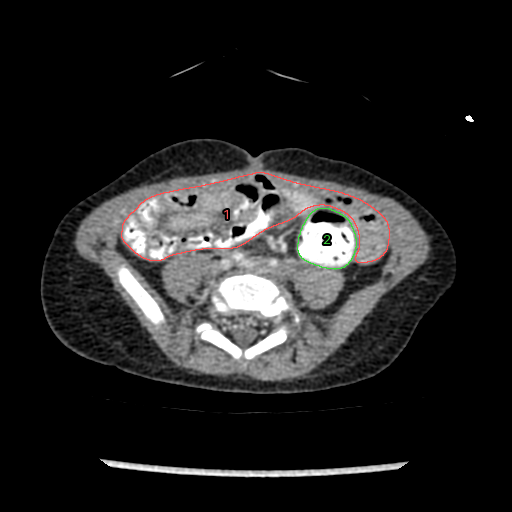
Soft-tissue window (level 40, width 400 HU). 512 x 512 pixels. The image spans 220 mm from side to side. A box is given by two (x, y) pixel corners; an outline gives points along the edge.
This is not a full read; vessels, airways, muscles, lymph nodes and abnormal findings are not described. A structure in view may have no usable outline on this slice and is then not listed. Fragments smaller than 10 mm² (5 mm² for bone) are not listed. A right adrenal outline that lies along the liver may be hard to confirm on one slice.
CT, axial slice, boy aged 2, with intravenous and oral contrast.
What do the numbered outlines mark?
1: small intestine
2: large intestine
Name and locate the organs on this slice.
[{"structure": "small intestine", "location": ["outline (255, 172) (342, 192) (367, 203) (387, 221) (389, 239) (386, 251) (375, 260) (357, 262) (359, 235) (353, 220) (343, 211) (323, 204) (308, 207) (295, 217) (269, 227) (232, 248) (196, 249) (161, 260) (149, 260) (135, 253) (123, 241) (124, 220) (145, 199) (163, 192)"], "area": "24.5 cm²"},
{"structure": "large intestine", "location": ["outline (317, 208) (329, 208) (339, 212) (351, 223) (355, 233) (356, 247) (351, 260) (344, 267) (335, 269) (321, 267) (304, 260) (298, 253) (297, 243) (302, 225) (308, 215)"], "area": "5.3 cm²"},
{"structure": "bones", "location": ["outline (122, 268) (128, 270) (157, 304) (163, 317) (157, 323) (153, 322) (145, 314) (137, 302) (121, 283) (118, 273)", "outline (204, 323) (209, 324) (213, 330) (217, 331) (239, 348) (241, 351) (240, 356) (238, 358) (235, 358) (223, 348) (219, 347) (210, 341) (203, 339) (201, 337) (202, 333) (200, 331) (199, 332) (197, 328)", "(213, 274)-(287, 316)", "(244, 329)-(286, 359)"]},
{"structure": "skin surface", "location": ["outline (193, 139) (220, 140) (257, 152) (295, 148) (344, 161) (400, 188) (436, 219) (453, 248) (453, 280) (388, 366) (366, 379) (332, 389) (294, 394) (229, 393) (175, 385) (128, 373) (79, 355) (56, 336) (44, 312) (41, 277) (48, 246) (62, 219) (86, 197) (147, 156)"]}]